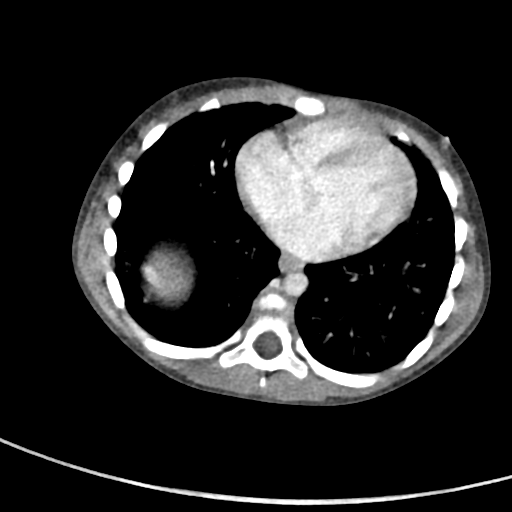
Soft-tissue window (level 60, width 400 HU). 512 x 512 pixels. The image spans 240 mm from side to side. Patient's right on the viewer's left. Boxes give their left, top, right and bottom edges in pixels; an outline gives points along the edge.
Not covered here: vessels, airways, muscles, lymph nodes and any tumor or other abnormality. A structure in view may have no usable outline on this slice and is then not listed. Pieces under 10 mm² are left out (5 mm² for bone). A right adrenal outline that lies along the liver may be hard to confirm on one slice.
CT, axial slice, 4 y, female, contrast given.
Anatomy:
| Structure | Location |
|---|---|
| Right lung | outline (241, 104) (259, 104) (266, 108) (277, 106) (290, 112) (246, 137) (233, 158) (235, 197) (241, 211) (277, 251) (276, 272) (252, 297) (243, 320) (224, 339) (208, 345) (174, 343) (167, 336) (152, 332) (134, 316) (120, 276) (135, 276) (131, 291) (143, 313) (155, 319) (160, 329) (186, 315) (200, 294) (204, 239) (177, 221) (166, 221) (152, 228) (135, 259) (126, 258) (123, 255) (127, 251) (125, 249) (119, 253) (116, 233) (122, 197) (140, 159) (173, 126) (198, 114) with a hole (225, 136) (228, 137) (226, 146) (234, 146) (228, 167) (223, 170) (221, 161) (225, 151) (220, 153) (216, 147) with a hole (211, 157) (216, 161) (216, 178) (213, 181) (209, 179) (207, 164) with a hole (252, 245) (258, 250) (255, 260) (250, 262) (242, 251) |
| Liver | outline (163, 243) (179, 246) (188, 255) (193, 266) (194, 279) (191, 292) (186, 300) (178, 306) (163, 306) (151, 301) (142, 287) (140, 278) (142, 261) (153, 247) |
| Heart | outline (306, 119) (348, 122) (378, 133) (406, 157) (416, 184) (411, 209) (389, 232) (357, 252) (324, 261) (311, 261) (278, 246) (246, 209) (236, 180) (236, 160) (248, 140) (279, 124) |
| Spinal canal | left=255, top=332, right=280, bottom=358 |
| Esophagus | left=280, top=254, right=301, bottom=271 |
| Left lung | outline (413, 153) (418, 154) (435, 173) (453, 222) (451, 272) (442, 289) (437, 310) (430, 320) (423, 323) (419, 339) (402, 357) (383, 363) (375, 361) (375, 355) (368, 348) (359, 353) (359, 342) (364, 336) (356, 329) (355, 320) (343, 311) (334, 321) (347, 327) (350, 358) (340, 366) (324, 363) (306, 346) (296, 321) (298, 302) (310, 291) (312, 284) (306, 269) (344, 262) (365, 250) (378, 250) (404, 231) (413, 219) (420, 188) with a hole (407, 258) (414, 262) (425, 260) (427, 266) (401, 278) (396, 270) with a hole (344, 262) (357, 271) (364, 271) (368, 263) (375, 263) (379, 269) (373, 277) (367, 276) (361, 283) (346, 284) (340, 267) with a hole (406, 281) (424, 289) (418, 299) (405, 290) (403, 285) with a hole (395, 301) (398, 306) (396, 314) (388, 324) (386, 306) with a hole (372, 321) (389, 336) (385, 346) (370, 327) with a hole (330, 326) (336, 337) (323, 346) (317, 332) |
| Left nipple region | left=442, top=137, right=448, bottom=149 |
| Bones | left=104, top=228, right=115, bottom=253; left=106, top=273, right=123, bottom=308; left=108, top=195, right=120, bottom=217; left=118, top=162, right=133, bottom=184; outline (131, 323) (134, 324) (149, 338) (159, 342) (186, 348) (205, 349) (216, 347) (227, 341) (238, 331) (240, 333) (240, 337) (236, 341) (225, 345) (210, 357) (171, 358) (167, 356) (162, 356) (148, 349) (145, 346) (143, 339) (137, 334); left=142, top=124, right=165, bottom=149; left=201, top=98, right=219, bottom=109; outline (265, 316) (274, 319) (281, 318) (286, 323) (291, 337) (291, 350) (307, 367) (307, 373) (304, 377) (299, 378) (283, 368) (273, 370) (260, 369) (245, 362) (228, 367) (223, 367) (220, 364) (220, 357) (224, 353) (237, 347) (244, 340) (247, 331) (260, 318) with a hole (267, 329) (273, 330) (280, 337) (283, 347) (282, 352) (270, 360) (262, 359) (252, 347) (252, 342) (256, 336); left=260, top=294, right=285, bottom=309; left=295, top=97, right=323, bottom=115; outline (299, 338) (311, 357) (320, 364) (332, 370) (347, 374) (362, 376) (373, 375) (377, 377) (376, 380) (371, 385) (365, 387) (352, 387) (333, 382) (319, 375) (314, 371) (307, 359) (297, 350) (296, 342); left=400, top=134, right=406, bottom=139; outline (431, 331) (432, 341) (426, 351) (411, 365) (401, 367) (411, 351) (420, 342) (424, 340); outline (457, 258) (462, 259) (464, 263) (464, 272) (459, 282) (451, 289) (451, 295) (454, 301) (454, 306) (447, 318) (442, 323) (437, 325) (435, 323) (435, 318) (441, 304) (447, 297) (452, 270) (458, 261); left=439, top=170, right=458, bottom=206; left=455, top=218, right=468, bottom=250 |
| Skin surface | outline (233, 76) (268, 78) (380, 102) (401, 109) (450, 137) (449, 141) (469, 173) (481, 207) (489, 247) (489, 293) (474, 329) (450, 354) (426, 372) (384, 394) (341, 405) (278, 404) (213, 393) (181, 383) (148, 364) (112, 332) (86, 299) (74, 273) (72, 240) (80, 207) (103, 159) (126, 128) (164, 95) (194, 82) |